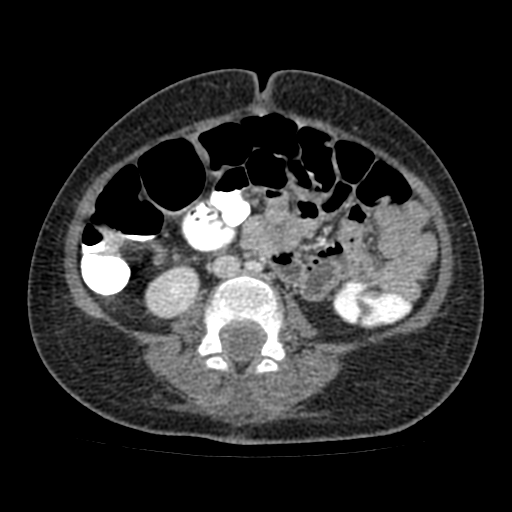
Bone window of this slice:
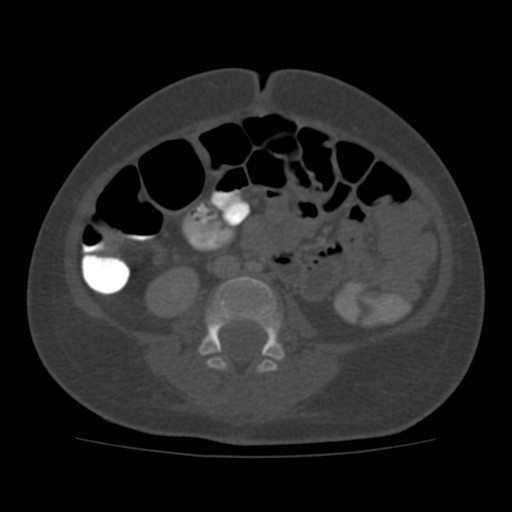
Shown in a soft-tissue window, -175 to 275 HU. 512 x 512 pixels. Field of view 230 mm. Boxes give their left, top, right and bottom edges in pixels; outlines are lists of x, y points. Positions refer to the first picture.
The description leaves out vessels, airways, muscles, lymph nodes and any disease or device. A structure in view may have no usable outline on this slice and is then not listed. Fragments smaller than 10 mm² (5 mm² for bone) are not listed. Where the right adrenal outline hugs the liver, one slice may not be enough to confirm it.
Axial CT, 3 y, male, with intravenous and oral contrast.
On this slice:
| Organ or tissue | Where |
|---|---|
| Small bowel | outline (261, 111) (287, 114) (350, 137) (391, 161) (410, 179) (431, 220) (438, 247) (428, 287) (418, 300) (412, 301) (399, 291) (348, 277) (327, 298) (308, 302) (287, 289) (261, 261) (242, 251) (223, 250) (201, 263) (163, 265) (156, 262) (148, 246) (160, 236) (166, 220) (188, 211) (202, 199) (212, 181) (219, 179) (229, 168) (242, 166) (247, 161) (254, 146) (240, 121) (247, 114) |
| Large bowel | outline (225, 121) (237, 122) (252, 145) (245, 161) (212, 178) (200, 198) (187, 209) (175, 213) (163, 210) (163, 226) (155, 237) (139, 242) (124, 238) (119, 258) (130, 269) (127, 283) (113, 295) (93, 291) (80, 271) (80, 240) (84, 223) (105, 182) (122, 165) (129, 162) (137, 165) (137, 157) (156, 142); outline (347, 280) (363, 282) (380, 290) (400, 294) (408, 299) (413, 306) (404, 318) (389, 325) (380, 327) (350, 325) (344, 322) (334, 309) (335, 292) |
| Right kidney | outline (179, 265) (191, 266) (198, 272) (200, 285) (197, 294) (188, 309) (181, 315) (172, 319) (157, 317) (149, 311) (146, 305) (146, 288) (157, 275) |
| Bone | outline (234, 277) (254, 279) (270, 288) (281, 318) (277, 331) (277, 341) (284, 353) (281, 359) (262, 355) (261, 350) (267, 340) (267, 334) (258, 322) (245, 317) (231, 319) (219, 329) (221, 351) (204, 355) (198, 351) (207, 333) (208, 304) (218, 288) (226, 280); left=206, top=357, right=226, bottom=369; left=257, top=359, right=277, bottom=372 |
| Body surface (skin) | outline (221, 69) (238, 69) (260, 75) (304, 70) (349, 84) (386, 106) (414, 129) (452, 178) (471, 219) (481, 257) (484, 284) (481, 328) (471, 361) (458, 384) (435, 409) (409, 427) (374, 438) (265, 446) (158, 435) (120, 425) (95, 413) (70, 395) (44, 365) (30, 330) (28, 278) (40, 229) (56, 195) (91, 146) (128, 111) (179, 80) |